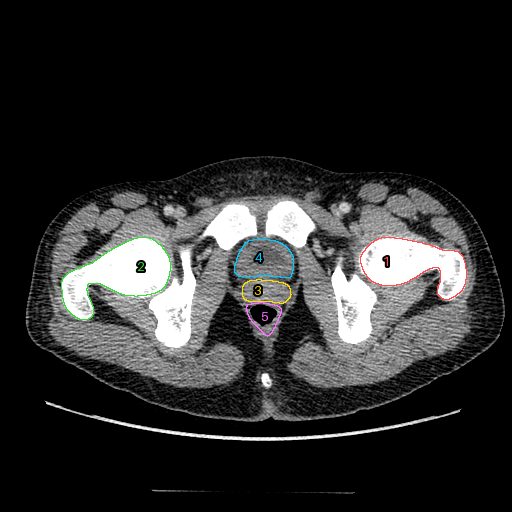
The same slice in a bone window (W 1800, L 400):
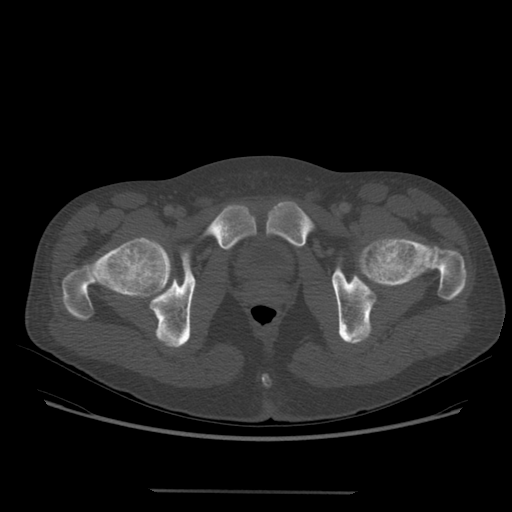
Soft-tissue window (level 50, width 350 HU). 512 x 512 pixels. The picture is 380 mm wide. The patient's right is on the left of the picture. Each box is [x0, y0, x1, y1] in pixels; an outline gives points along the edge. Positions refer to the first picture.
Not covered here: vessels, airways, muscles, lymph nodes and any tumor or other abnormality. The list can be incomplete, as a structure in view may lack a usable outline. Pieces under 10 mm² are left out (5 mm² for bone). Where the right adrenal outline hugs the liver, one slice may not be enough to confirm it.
Transverse CT slice, male, 15 years old, with intravenous and oral contrast.
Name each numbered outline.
1: left proximal femur
2: right proximal femur
3: prostate
4: urinary bladder
5: rectum
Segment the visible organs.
| Structure | Location |
|---|---|
| Right proximal femur | outline 137,237 152,238 167,253 170,271 165,286 155,293 134,296 118,293 99,283 89,283 86,289 93,306 92,316 79,319 72,315 63,302 62,278 68,272 91,263 112,248 |
| Urinary bladder | outline 253,239 275,240 285,245 293,256 293,270 291,276 238,276 234,272 234,265 238,253 245,242 |
| Prostate | outline 256,279 272,280 287,284 290,288 290,297 283,303 271,301 248,301 244,299 242,296 243,284 249,280 |
| Rectum | outline 258,302 274,304 281,308 281,312 275,327 272,332 267,336 251,321 247,314 247,304 |
| Left proximal femur | outline 381,237 402,238 430,244 443,250 458,251 463,256 466,268 466,279 462,290 449,299 441,298 437,294 440,281 440,271 437,267 430,268 401,284 381,285 371,281 362,269 360,256 371,242 |
| Other bones | outline 184,251 189,253 189,266 196,282 190,308 190,337 183,345 170,347 160,341 155,335 157,318 150,309 149,304 154,296 160,291 163,292 171,285 174,278 180,285 183,282 184,269 181,254; outline 232,204 244,205 248,209 249,213 255,218 256,233 247,235 238,240 229,249 224,249 220,247 212,235 204,235 204,233 215,217 226,206; [262, 374, 269, 385]; outline 281,201 294,202 309,217 314,225 311,231 308,233 306,241 302,246 295,246 277,234 266,234 266,221 268,218 268,212; outline 338,266 348,282 356,275 375,294 376,300 370,312 371,331 365,339 357,343 345,342 337,331 337,304 335,302 331,277 |
| Skin surface | outline 253,156 291,158 334,172 410,174 429,180 452,194 478,224 497,272 503,296 503,318 495,340 456,371 390,405 337,420 252,423 196,417 147,403 98,381 33,341 26,325 26,306 36,253 47,227 66,205 105,186 168,180 215,162 |